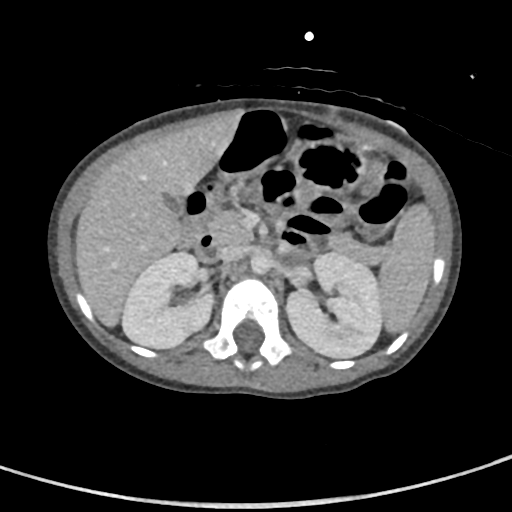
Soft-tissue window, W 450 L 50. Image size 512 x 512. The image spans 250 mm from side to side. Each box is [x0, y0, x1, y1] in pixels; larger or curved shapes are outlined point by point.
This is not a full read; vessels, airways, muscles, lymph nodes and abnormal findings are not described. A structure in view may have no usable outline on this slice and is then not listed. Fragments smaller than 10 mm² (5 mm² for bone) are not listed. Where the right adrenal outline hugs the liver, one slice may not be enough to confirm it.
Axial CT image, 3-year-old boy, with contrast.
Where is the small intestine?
Outline 256,179 259,200 265,204 276,206 279,208 280,212 276,217 270,216 253,203 241,201 238,197 237,192 244,185; outline 350,202 354,205 351,211 351,222 345,231 363,244 378,246 387,244 389,246 387,257 377,265 368,267 354,257 337,250 327,250 306,256 278,239 285,222 295,212 319,217 336,217 347,211; 9.4 cm².
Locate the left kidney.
Outline 327,252 344,254 362,264 371,272 379,287 379,333 366,351 351,357 336,358 315,351 297,335 288,317 287,299 293,292 300,291 319,307 327,319 333,323 338,320 330,310 338,292 321,285 314,270 316,258; 16.3 cm².
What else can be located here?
- Spinal canal: [232, 319, 265, 354]
- Liver: outline 239,109 242,111 229,141 209,170 183,193 164,188 157,191 159,204 180,222 177,239 169,251 150,262 133,280 118,321 110,326 101,323 87,301 77,268 80,215 94,182 109,164 128,150; 37.0 cm²
- Gallbladder: [158, 190, 183, 215]; 1.0 cm²
- Spleen: outline 420,203 427,205 433,216 432,268 415,315 403,330 393,333 387,331 383,325 379,275 388,260 400,219 409,208; 11.9 cm²
- Stomach: outline 322,141 346,141 356,146 363,153 365,170 361,180 351,191 343,194 323,191 307,185 298,176 295,167 298,151 309,143; 7.4 cm²
- Pancreas: [210, 210, 248, 244]; 2.4 cm²
- Duodenum: [195, 231, 221, 263]; 1.6 cm²
- Large intestine: outline 256,108 270,108 282,116 291,131 288,147 253,177 230,182 225,188 221,211 211,219 209,228 195,238 193,250 175,250 184,213 181,197 192,188 216,178 217,162 229,144 240,116 245,110; outline 279,165 291,169 307,187 341,198 346,205 345,211 338,215 316,215 298,209 283,209 262,201 259,190 260,175 268,168; [295, 122, 338, 141]; outline 390,157 403,161 409,169 411,177 409,199 389,230 380,237 369,240 355,229 353,223 354,209 364,199 358,188 365,175 368,160 383,161; 30.1 cm²
- Right kidney: outline 174,252 186,252 195,257 198,271 189,285 175,283 171,287 170,305 185,304 212,292 209,320 174,347 147,347 128,338 122,328 122,314 128,293 138,276 153,262; 13.9 cm²
- Bones: [78, 296, 90, 316]; [134, 346, 153, 356]; outline 244,280 256,280 263,284 277,304 279,335 288,346 289,351 276,363 269,362 261,353 260,349 266,333 262,325 250,315 239,321 232,330 236,350 231,355 224,358 215,357 204,345 219,332 226,295 235,285; [235, 360, 242, 367]; [252, 362, 261, 369]; [333, 362, 351, 368]; [388, 335, 405, 352]; [434, 260, 443, 280]
- Skin surface: outline 222,98 327,102 370,112 404,128 441,167 455,196 461,221 459,275 453,296 436,329 396,371 347,391 301,399 240,393 188,393 154,385 119,369 97,353 70,322 52,283 46,249 50,214 66,177 91,150 117,132 167,110